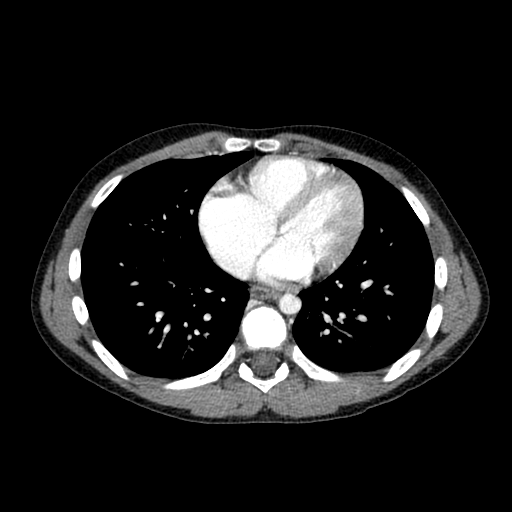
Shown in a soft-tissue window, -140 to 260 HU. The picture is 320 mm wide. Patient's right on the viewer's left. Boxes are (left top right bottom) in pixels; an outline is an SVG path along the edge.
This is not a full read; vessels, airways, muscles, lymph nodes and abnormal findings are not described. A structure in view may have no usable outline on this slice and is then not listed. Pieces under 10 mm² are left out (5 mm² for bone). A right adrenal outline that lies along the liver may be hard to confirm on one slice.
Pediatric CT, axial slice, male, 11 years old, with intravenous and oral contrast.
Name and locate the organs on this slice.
Vertebral canal: outline M260 352L271 353L276 360L275 370L269 375H260L253 368L252 359Z
Right lung: outline M236 152L251 155L218 177L204 193L197 210L191 207L189 214H195L197 233L209 259L246 286L247 300L237 332L225 352L203 371L171 376L137 371L123 363L104 344L86 304L82 284V249L90 223L116 187L143 168L165 160H196Z with a hole M133 279H138L140 284L129 286Z with a hole M157 309L168 311L148 336L147 331L154 324L153 313Z with a hole M206 311L213 316L208 322L201 318Z with a hole M168 321L172 328L158 350L155 346L161 337V328Z with a hole M194 327L208 331L210 335L207 339L194 336L190 341L194 351L189 350L182 359L187 343L185 335Z
Left lung: outline M341 160L364 166L403 197L421 224L433 262L429 310L419 334L394 360L369 369L323 365L300 348L293 332L304 304L301 292L330 277L350 256L364 229V190L338 164Z with a hole M368 277L374 283L360 294L359 282Z with a hole M336 278L343 283V288L335 286L333 281Z with a hole M386 283L395 293L393 296H386L381 290Z with a hole M322 309L333 317L343 310L348 317L338 326L360 343L335 329L320 338L319 330L325 326L318 315Z with a hole M362 312L368 317L365 324L353 318Z
Heart: outline M269 154L300 156L339 168L355 181L361 193V230L353 247L331 273L299 289H279L231 275L213 259L200 231L198 215L208 191L234 169Z
Esophagus: outline M256 285L263 286L275 291L278 294V298L275 300H262L252 298L250 295V289Z
Bone: outline M74 250H77L79 252L80 271L78 277L72 280L68 273V265L70 256Z; outline M76 296L82 300L87 310V319L83 323H80L77 320L72 308V300Z; outline M116 176L121 177L116 185L97 205L93 206L91 204L96 194L107 182Z; outline M94 340L98 342L117 361L121 366L126 378H123L115 373L101 359L93 346L92 342Z; outline M232 345L235 348L234 357L231 362L221 371L219 376L215 380L190 388L172 389L166 387L168 384L173 382L193 377L206 372L215 366L225 356Z; outline M229 138L248 140L250 142L249 147H244L237 150H228L225 146V143Z; outline M242 363L245 364L251 370L252 377L255 379H272L275 376L276 371L283 363H285L287 366L288 373L282 380L274 384L266 392H264L257 386L240 376L239 369Z; outline M264 305L276 308L281 314L285 324V337L280 344L275 347L271 348L264 346L251 348L246 343V339L242 330L243 320L249 312Z; (255 140 279 150); outline M295 346L310 362L335 375L338 378V380L326 381L315 379L309 376L294 360L292 356Z; outline M412 350L420 351L417 359L412 365L396 378L388 381L384 380L391 367L399 359Z; outline M403 188L410 191L418 199L428 215V223L425 224L419 218L406 198Z; outline M438 304L442 308V318L437 330L430 337L426 329V324L432 308Z; outline M439 258H442L444 260L447 269L446 283L441 288L435 282V264Z
Body surface (skin): outline M186 123L240 128L297 124L331 126L373 138L409 159L441 196L471 245L485 276L488 311L473 342L441 373L391 401L349 417L309 423L215 424L185 421L123 399L68 367L45 343L31 312L36 269L52 229L77 184L104 157L145 134Z